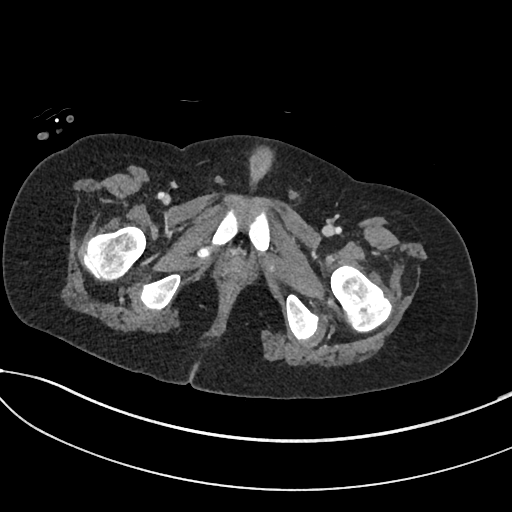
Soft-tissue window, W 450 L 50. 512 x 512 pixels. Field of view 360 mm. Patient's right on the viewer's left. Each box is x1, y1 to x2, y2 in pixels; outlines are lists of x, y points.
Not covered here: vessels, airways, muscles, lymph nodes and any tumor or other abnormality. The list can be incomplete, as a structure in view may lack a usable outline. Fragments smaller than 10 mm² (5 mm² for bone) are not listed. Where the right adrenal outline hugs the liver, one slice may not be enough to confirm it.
Transverse CT slice, 12-year-old male, with contrast.
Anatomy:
| Label | Position |
|---|---|
| Rectum | x1=222 y1=279 x2=236 y2=293 |
| Prostate gland | outline [229, 253, 233, 255, 241, 255, 246, 259, 248, 265, 248, 272, 246, 278, 243, 281, 237, 281, 232, 277, 220, 277, 219, 262, 222, 257] |
| Upper right femur | outline [127, 226, 136, 226, 143, 231, 146, 238, 144, 251, 119, 279, 103, 281, 94, 277, 83, 260, 83, 250, 88, 240, 97, 234, 114, 232] |
| Upper left femur | outline [344, 264, 360, 270, 382, 289, 391, 302, 391, 311, 388, 318, 379, 327, 368, 333, 359, 333, 350, 327, 341, 304, 331, 290, 331, 274, 337, 267] |
| Remaining bones | outline [174, 274, 177, 274, 180, 279, 178, 286, 170, 300, 159, 309, 148, 307, 141, 299, 144, 286, 146, 284, 156, 282]; x1=198 y1=248 x2=208 y2=257; outline [229, 212, 231, 212, 235, 217, 236, 232, 231, 238, 224, 243, 215, 244, 212, 241, 214, 234]; outline [262, 213, 265, 216, 269, 230, 269, 244, 267, 248, 263, 251, 256, 248, 250, 238, 249, 233, 250, 226, 255, 221, 256, 218]; outline [291, 294, 295, 296, 311, 313, 317, 317, 317, 326, 315, 331, 309, 337, 304, 339, 298, 339, 294, 335, 289, 326, 287, 319, 286, 300, 288, 296] |
| Body surface (skin) | outline [95, 134, 128, 134, 175, 146, 234, 135, 269, 138, 317, 156, 362, 182, 397, 188, 425, 200, 455, 227, 473, 268, 477, 313, 466, 348, 446, 369, 416, 383, 345, 397, 261, 399, 217, 395, 187, 385, 160, 381, 108, 363, 28, 325, 13, 310, 1, 284, 1, 237, 8, 216, 23, 183, 44, 159, 80, 138] |